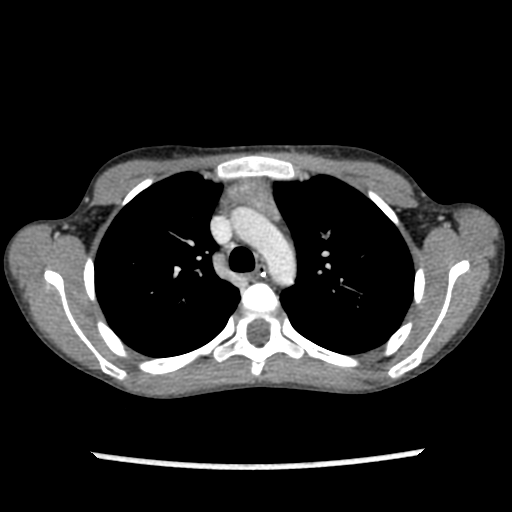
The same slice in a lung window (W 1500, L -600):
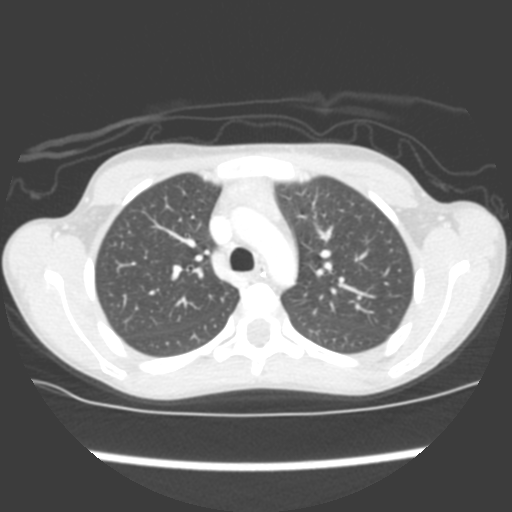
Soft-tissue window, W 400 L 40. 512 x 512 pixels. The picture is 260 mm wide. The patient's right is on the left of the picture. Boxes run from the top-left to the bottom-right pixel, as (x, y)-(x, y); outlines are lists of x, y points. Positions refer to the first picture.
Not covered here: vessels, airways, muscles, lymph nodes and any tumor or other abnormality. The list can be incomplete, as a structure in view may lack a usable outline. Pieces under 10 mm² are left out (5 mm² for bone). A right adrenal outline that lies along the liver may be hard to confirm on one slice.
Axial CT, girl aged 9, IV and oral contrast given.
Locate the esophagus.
At (247, 264)-(267, 281).
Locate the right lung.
Outline (181, 172) (195, 172) (205, 180) (221, 185) (221, 193) (209, 220) (209, 232) (217, 245) (211, 255) (211, 264) (221, 279) (239, 291) (239, 301) (223, 328) (203, 345) (178, 355) (153, 357) (125, 343) (108, 323) (96, 295) (94, 264) (100, 243) (118, 213) (153, 184).
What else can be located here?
Thymus: outline (249, 177) (266, 178) (269, 182) (273, 201) (271, 202) (254, 200) (237, 204) (230, 204) (224, 202) (223, 196) (226, 190) (237, 180)
Vertebral canal: outline (257, 319) (262, 319) (269, 325) (269, 337) (265, 342) (260, 344) (254, 344) (250, 342) (246, 336) (248, 324)
Left lung: outline (318, 174) (345, 182) (373, 202) (399, 230) (413, 261) (413, 297) (403, 320) (384, 343) (362, 353) (338, 353) (308, 339) (293, 327) (280, 303) (281, 292) (294, 283) (297, 260) (292, 237) (274, 199) (274, 185) (280, 181) (303, 181)
Bone: outline (47, 270) (59, 274) (63, 280) (66, 303) (75, 323) (94, 349) (106, 361) (125, 373) (122, 379) (115, 378) (106, 373) (101, 368) (100, 362) (96, 355) (73, 328) (65, 312) (62, 303) (62, 297) (59, 291) (53, 284) (48, 282) (44, 277) (44, 274); (84, 259)-(93, 299); outline (99, 322) (104, 324) (117, 337) (123, 348) (125, 354) (124, 355) (118, 355) (110, 349) (99, 331); outline (148, 179) (151, 182) (146, 187) (136, 193) (125, 203) (123, 202) (126, 196) (137, 185); outline (256, 284) (268, 287) (276, 298) (277, 304) (266, 313) (279, 322) (279, 331) (286, 340) (294, 346) (298, 345) (282, 330) (287, 319) (302, 337) (321, 348) (351, 358) (356, 362) (355, 365) (332, 364) (310, 355) (305, 350) (298, 358) (284, 351) (277, 351) (263, 361) (259, 373) (255, 374) (251, 369) (252, 359) (235, 353) (219, 361) (214, 356) (213, 348) (208, 353) (198, 354) (173, 371) (154, 374) (141, 368) (145, 362) (180, 356) (201, 348) (213, 340) (232, 318) (232, 333) (216, 345) (223, 346) (235, 336) (239, 321) (246, 317) (248, 312) (253, 312) (244, 306) (242, 299) (246, 291) with a hole (259, 315) (271, 323) (270, 339) (262, 348) (254, 347) (245, 337) (247, 323); outline (249, 156) (260, 156) (287, 162) (292, 167) (293, 175) (290, 177) (274, 177) (267, 174) (262, 174) (226, 177) (218, 174) (218, 166) (221, 164); outline (370, 192) (374, 193) (389, 207) (394, 213) (397, 222) (392, 220) (370, 197); (386, 323)-(411, 354); outline (463, 260) (466, 260) (468, 262) (469, 267) (466, 271) (460, 274) (453, 283) (446, 312) (425, 346) (419, 363) (414, 367) (394, 377) (391, 376) (388, 373) (390, 369) (410, 356) (419, 347) (431, 331) (445, 302) (448, 292) (449, 271) (454, 265); (414, 269)-(424, 302)
Body surface (skin): outline (267, 144) (332, 144) (375, 152) (401, 167) (433, 198) (475, 205) (496, 221) (505, 244) (501, 276) (483, 313) (454, 349) (419, 375) (371, 393) (245, 388) (157, 399) (127, 393) (81, 371) (58, 356) (37, 336) (1, 271) (1, 253) (17, 231) (32, 222) (67, 214) (80, 201) (97, 171) (124, 152) (162, 145) (218, 147)